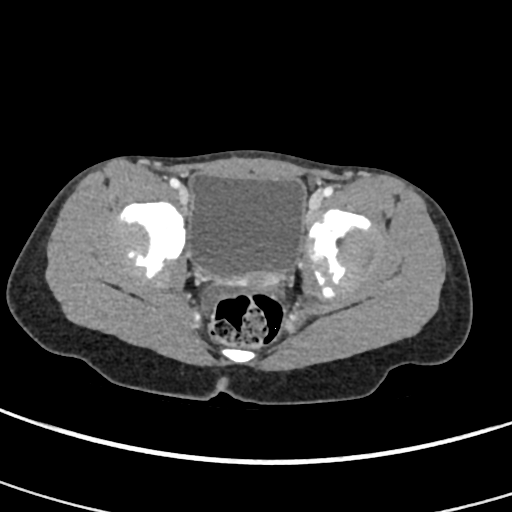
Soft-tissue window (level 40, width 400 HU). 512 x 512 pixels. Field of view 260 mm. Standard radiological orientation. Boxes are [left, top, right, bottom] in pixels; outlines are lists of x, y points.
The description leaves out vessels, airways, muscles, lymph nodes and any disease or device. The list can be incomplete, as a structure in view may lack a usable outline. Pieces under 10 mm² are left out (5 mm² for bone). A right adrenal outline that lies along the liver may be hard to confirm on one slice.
CT, axial slice, girl, 5 years old, with contrast.
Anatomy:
Urinary bladder: outline 197,172 293,177 303,183 305,207 300,248 297,262 290,271 224,278 210,275 192,262 189,178
Rectum: outline 252,293 268,294 283,304 285,314 277,337 269,345 256,349 215,344 210,339 208,326 218,301 225,296
Uterus and cervix: [249, 275, 280, 286]
Left femoral head: [351, 244, 360, 253]
Other bones: outline 154,202 166,202 176,210 182,218 185,235 179,254 174,258 165,258 160,269 149,277 146,274 146,268 136,264 136,258 139,255 145,257 148,253 150,246 149,234 140,223 136,221 128,222 122,219 120,215 131,204; [224, 350, 253, 361]; outline 329,210 340,210 356,214 364,217 369,222 369,226 366,229 353,226 335,240 335,247 337,250 335,258 344,269 343,274 337,282 332,278 333,274 330,271 328,259 325,256 317,259 313,257 315,239 310,236 310,229 312,226 317,222 321,223 324,219 324,215; [323, 287, 333, 296]
Skin surface: outline 230,150 263,150 329,164 377,168 400,176 429,195 451,224 469,275 471,324 459,349 440,363 400,367 371,393 357,399 302,405 261,405 228,397 181,399 122,387 80,361 48,351 24,331 8,307 8,278 41,215 72,178 94,164 120,156 193,156